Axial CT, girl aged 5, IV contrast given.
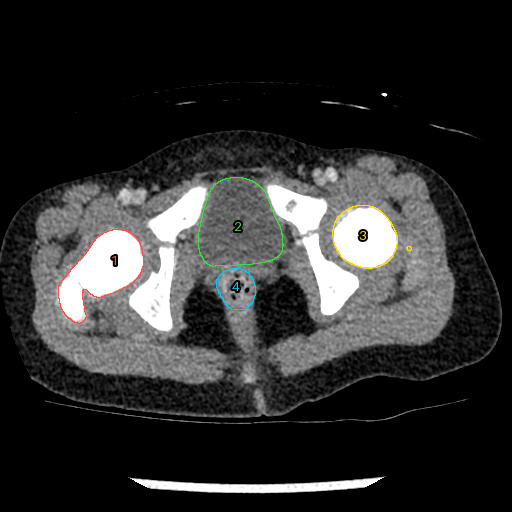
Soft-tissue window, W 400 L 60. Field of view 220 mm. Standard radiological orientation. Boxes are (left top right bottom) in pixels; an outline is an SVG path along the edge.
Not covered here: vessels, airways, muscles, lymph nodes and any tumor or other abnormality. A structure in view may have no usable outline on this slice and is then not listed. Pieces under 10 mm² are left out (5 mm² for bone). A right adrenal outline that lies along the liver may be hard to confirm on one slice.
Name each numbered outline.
1: right proximal femur
2: urinary bladder
3: left proximal femur
4: rectum
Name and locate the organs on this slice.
- Urinary bladder: outline M230 177L252 180L265 191L282 233V251L274 259L252 264L212 266L200 255L198 231L208 193L215 183Z
- Rectum: (216 268 255 310)
- Right proximal femur: outline M112 229L126 230L138 239L143 255L141 272L132 283L108 295L96 297L84 289L82 298L86 317L80 323L74 322L60 307L58 285L95 238Z
- Left proximal femur: outline M356 205H369L380 210L391 222L396 232L397 244L393 256L380 266L365 268L354 265L343 259L334 245L332 229L336 218L346 209Z
- Other bones: outline M160 247H171L174 251V268L169 294L172 326L168 330H159L152 326L129 303V297L135 290L149 278L152 272L157 273L159 271L161 263L159 255Z; outline M198 186L205 189V196L200 214L195 223L180 230L172 243L159 239L148 225L150 220L170 208L192 188Z; outline M269 185L281 186L298 194L315 199H322L326 204V210L321 217L318 226L313 230H308L301 234L294 224L279 216L276 213L268 195L267 187Z; outline M314 233L318 235L320 251L324 258L353 274L358 279V286L341 307L332 314H324L321 311L319 287L307 250L301 241L305 236L307 237Z
- Skin surface: outline M225 130L270 132L324 147L382 150L413 159L436 172L459 199L498 291L500 324L488 352L474 363L443 375L420 380L367 379L288 413L270 417L206 418L130 411L73 401L41 385L22 358L1 303L4 299L0 271L1 231L29 199L46 188L125 167L184 138Z